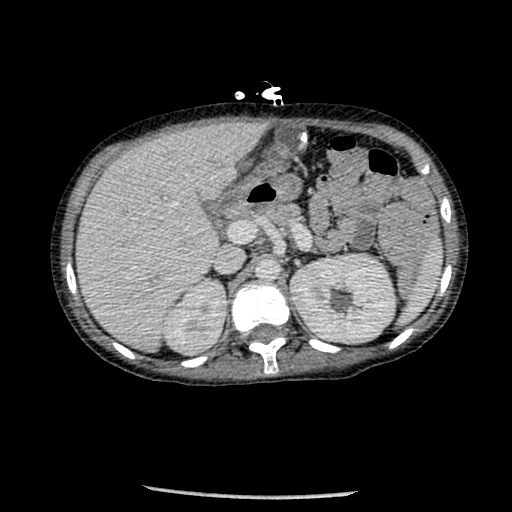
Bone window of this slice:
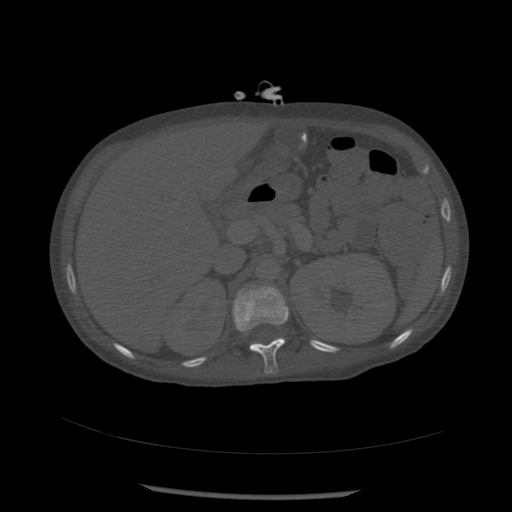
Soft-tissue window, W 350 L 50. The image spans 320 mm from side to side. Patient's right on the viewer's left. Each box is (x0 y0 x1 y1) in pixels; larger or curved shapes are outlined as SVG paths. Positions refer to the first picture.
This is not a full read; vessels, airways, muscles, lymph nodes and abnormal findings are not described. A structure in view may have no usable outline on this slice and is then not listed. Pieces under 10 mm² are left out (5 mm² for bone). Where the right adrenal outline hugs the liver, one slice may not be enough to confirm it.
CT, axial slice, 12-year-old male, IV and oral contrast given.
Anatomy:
Liver: outline M260 122L265 123L263 133L257 143L235 162L237 175L216 198L206 199L197 195L219 238V246L209 269L167 308L158 350H139L121 342L92 315L78 280V231L93 187L116 158L145 142L201 126Z
Right kidney: outline M208 279L218 280L225 290L226 315L223 328L219 338L211 347L195 355H187L172 348L166 342L164 338L166 317L170 309L189 289Z
Small bowel: outline M288 121H297L303 124L306 131L305 149L295 157L289 169L274 177L266 176L252 181L236 198L221 207L220 215L226 227L225 235H222L201 200L212 203L217 201L228 189L243 178L269 144L275 125Z; outline M372 147L396 154L403 178L421 176L431 191L436 208L423 207L402 197L390 199L378 210L371 247L348 246L323 253L314 241L308 214V200L317 190L316 180L325 172L342 186L358 185L368 172Z
Duodenum: outline M266 179H270L272 181L280 200L279 203L274 205L255 207L231 219H227L224 217V209L238 200L249 186Z
Vertebral canal: (250 323 278 341)
Pancreas: (272 204 300 225)
Stomach: (275 173 301 202)
Left kidney: outline M351 252L368 254L383 264L393 285L395 310L374 338L347 344L312 332L294 304L289 283L302 266Z
Large bowel: (326 134 368 184); outline M397 201H405L416 208L433 212L440 227V232L423 248L404 300L399 292L397 271L377 240L380 213L387 204Z
Spleen: outline M438 237L441 239L442 244V263L439 279L435 289L424 308L415 318L403 325H396L395 322L408 299L418 275L424 253L428 245Z
Bone: (66 264 75 292); (114 343 134 358); (182 356 206 367); (232 286 288 331); outline M279 337H282L285 341L275 352V363L277 369L273 370L272 372L266 373L264 370L265 364L262 355L256 351L251 350L249 346L250 344L255 342L266 345L272 340Z; (310 339 338 352); (390 329 412 347); (422 168 427 174); (440 266 450 292); (441 199 450 221)
Body surface (skin): outline M227 100H264L279 107L289 102L362 106L399 120L433 151L451 178L461 201L467 225L468 254L455 306L446 321L424 344L403 357L341 379L187 385L128 373L105 361L79 337L60 305L50 267L54 216L70 178L94 147L130 124L174 110Z